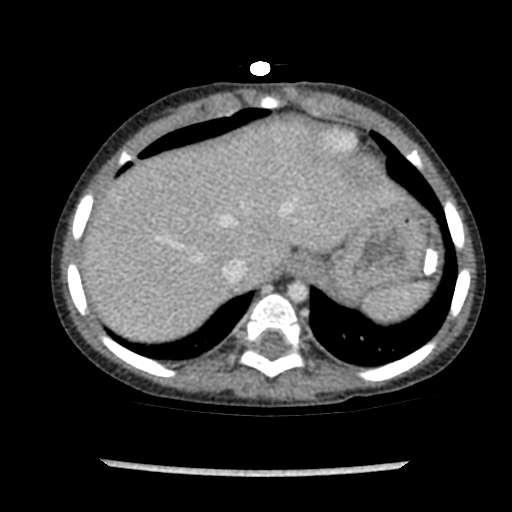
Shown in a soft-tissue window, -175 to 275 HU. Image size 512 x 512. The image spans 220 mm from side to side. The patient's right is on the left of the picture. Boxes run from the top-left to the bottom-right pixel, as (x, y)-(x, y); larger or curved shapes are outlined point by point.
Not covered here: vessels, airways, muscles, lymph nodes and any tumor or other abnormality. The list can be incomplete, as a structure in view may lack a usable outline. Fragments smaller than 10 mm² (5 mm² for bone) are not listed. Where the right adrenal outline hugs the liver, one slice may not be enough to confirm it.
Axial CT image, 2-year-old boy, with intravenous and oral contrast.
Anatomy:
Liver: outline (280, 117) (318, 122) (312, 146) (321, 160) (341, 164) (359, 155) (370, 156) (388, 179) (422, 207) (393, 202) (373, 209) (327, 252) (290, 245) (281, 256) (280, 270) (276, 274) (226, 294) (192, 326) (173, 337) (133, 337) (110, 326) (86, 294) (83, 258) (92, 223) (114, 186) (129, 171) (145, 162)
Right lung: outline (248, 109) (261, 111) (263, 114) (249, 119) (221, 133) (202, 139) (197, 139) (182, 145) (175, 145) (167, 149) (162, 149) (150, 155) (144, 155) (145, 150) (149, 146) (172, 132) (188, 126) (193, 126) (195, 124) (202, 124) (204, 122) (218, 120) (221, 118) (230, 118) (238, 112); outline (248, 295) (249, 302) (245, 310) (226, 334) (218, 341) (212, 342) (210, 341) (210, 337) (205, 335) (203, 339) (193, 343) (195, 352) (191, 355) (176, 356) (170, 349) (169, 346) (171, 344) (185, 340) (199, 332) (217, 312) (230, 301) (241, 296)
Vertebral canal: (258, 328)-(285, 359)
Esophagus: (284, 253)-(315, 275)
Left lung: outline (377, 135) (420, 174) (439, 203) (455, 260) (455, 283) (447, 312) (426, 341) (399, 357) (363, 364) (342, 359) (318, 339) (310, 324) (312, 291) (317, 290) (341, 308) (357, 312) (381, 329) (392, 329) (411, 320) (432, 301) (444, 277) (448, 251) (438, 218) (390, 174) (388, 155) (376, 140)
Heart: (315, 127)-(358, 161)
Stomach: outline (394, 205) (414, 208) (423, 220) (427, 242) (421, 272) (410, 279) (375, 285) (368, 289) (359, 304) (347, 305) (332, 288) (329, 277) (331, 259) (363, 221)
Spleen: (363, 281)-(435, 322)
Large bowel: (425, 248)-(438, 274)
Bone: outline (71, 264) (75, 266) (82, 285) (86, 302) (84, 313) (80, 312) (76, 307) (70, 293) (67, 274) (68, 268); (72, 195)-(92, 238); outline (104, 337) (110, 339) (123, 348) (139, 356) (152, 360) (165, 369) (172, 371) (174, 373) (173, 375) (166, 377) (159, 376) (133, 366) (117, 356) (104, 343); (120, 152)-(129, 163); outline (247, 351) (252, 351) (271, 362) (281, 357) (289, 355) (294, 351) (300, 357) (302, 364) (299, 366) (294, 366) (285, 369) (273, 376) (270, 376) (259, 369) (242, 362) (242, 356); outline (269, 295) (278, 295) (282, 297) (289, 303) (293, 310) (296, 318) (294, 323) (299, 327) (298, 342) (295, 348) (279, 328) (267, 327) (255, 339) (250, 340) (248, 338) (247, 326) (252, 320) (251, 315) (253, 310) (262, 299); (261, 97)-(277, 107); outline (429, 344) (432, 344) (433, 347) (423, 359) (410, 368) (394, 376) (382, 380) (373, 381) (368, 380) (360, 375) (369, 370) (374, 370) (398, 360) (401, 360); (407, 150)-(421, 166); (445, 202)-(464, 247); (451, 270)-(469, 315)
Body surface (skin): outline (256, 74) (292, 81) (345, 85) (383, 100) (420, 131) (457, 184) (479, 233) (485, 286) (479, 314) (467, 341) (455, 357) (434, 375) (398, 391) (326, 406) (262, 409) (202, 405) (155, 397) (125, 385) (89, 360) (64, 329) (52, 296) (52, 241) (68, 196) (96, 152) (126, 120) (168, 94) (203, 84) (242, 80)